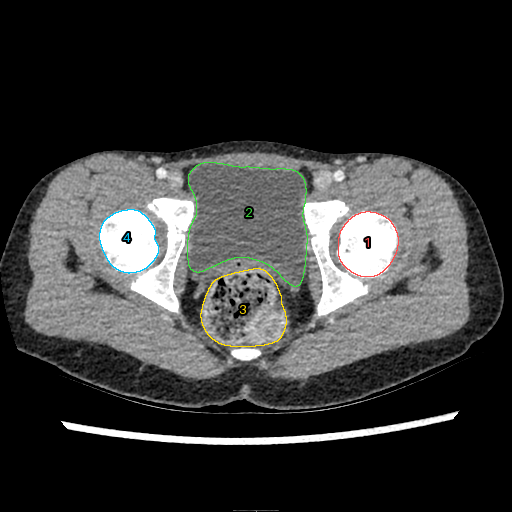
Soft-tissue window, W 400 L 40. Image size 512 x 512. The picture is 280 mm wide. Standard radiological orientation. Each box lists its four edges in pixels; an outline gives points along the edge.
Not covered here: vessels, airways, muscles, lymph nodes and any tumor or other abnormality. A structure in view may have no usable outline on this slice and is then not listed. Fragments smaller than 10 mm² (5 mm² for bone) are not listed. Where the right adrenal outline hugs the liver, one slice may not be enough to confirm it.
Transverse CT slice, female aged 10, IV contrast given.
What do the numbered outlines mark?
1: head of the left femur
2: bladder
3: rectum
4: head of the right femur
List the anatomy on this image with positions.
- Bladder: outline (203, 162) (292, 169) (303, 177) (306, 193) (302, 215) (307, 243) (299, 285) (289, 284) (267, 264) (248, 257) (228, 259) (199, 272) (190, 269) (187, 239) (196, 214) (196, 201) (188, 184) (188, 174)
- Rectum: outline (253, 268) (265, 270) (277, 285) (286, 316) (284, 331) (277, 341) (264, 345) (230, 346) (218, 343) (207, 334) (200, 317) (208, 288) (221, 276)
- Head of the right femur: outline (127, 209) (138, 210) (148, 218) (155, 229) (154, 238) (158, 245) (156, 257) (146, 268) (129, 273) (120, 271) (109, 263) (99, 240) (99, 232) (103, 221) (113, 213)
- Head of the left femur: outline (365, 211) (376, 212) (388, 218) (395, 227) (398, 236) (397, 250) (392, 261) (382, 272) (374, 276) (360, 276) (351, 272) (342, 264) (338, 256) (340, 230) (348, 219)
- Remaining bones: outline (156, 198) (187, 200) (193, 203) (194, 208) (187, 229) (181, 232) (185, 236) (185, 240) (174, 271) (172, 286) (178, 302) (177, 311) (170, 311) (131, 288) (132, 282) (138, 276) (159, 265) (166, 254) (168, 225) (147, 206); left=232, top=349, right=260, bottom=359; outline (330, 200) (343, 202) (348, 210) (336, 219) (329, 230) (329, 256) (340, 271) (346, 272) (364, 286) (366, 285) (367, 292) (333, 311) (318, 315) (317, 308) (322, 296) (321, 272) (311, 244) (311, 239) (315, 235) (310, 232) (305, 222) (304, 205) (308, 202)
- Body surface (skin): outline (238, 140) (278, 142) (332, 153) (395, 154) (419, 160) (451, 176) (475, 203) (497, 260) (503, 301) (494, 325) (456, 359) (408, 381) (349, 405) (294, 413) (245, 403) (190, 408) (120, 397) (91, 387) (21, 349) (1, 298) (1, 247) (26, 197) (43, 177) (64, 164) (97, 152) (175, 152)